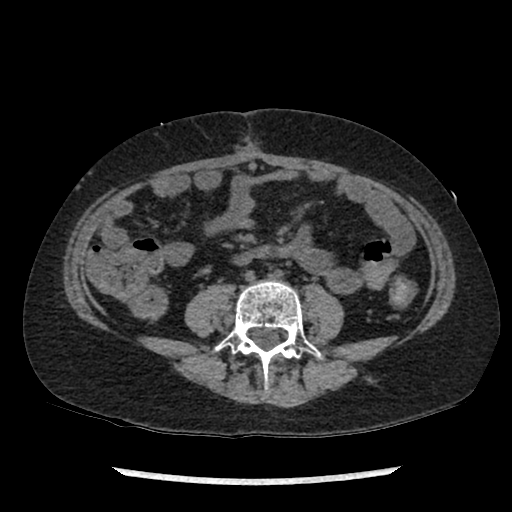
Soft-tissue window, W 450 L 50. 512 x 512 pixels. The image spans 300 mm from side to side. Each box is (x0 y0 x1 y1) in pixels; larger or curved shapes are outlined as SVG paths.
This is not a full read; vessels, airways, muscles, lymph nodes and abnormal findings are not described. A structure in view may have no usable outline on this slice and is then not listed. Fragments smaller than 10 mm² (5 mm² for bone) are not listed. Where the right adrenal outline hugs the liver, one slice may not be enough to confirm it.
CT, axial slice, boy, 10 years old.
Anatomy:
- Small intestine: outline M121 200H128L131 202L132 208L126 213L118 216L113 221V224L117 227L124 228L128 232L129 237L126 241L115 248H111L104 243L100 235L96 231V228L99 222L108 211Z; (151 174 189 197); (164 242 194 267); (193 170 222 191); outline M281 169L296 171L299 173V176L296 178L255 183L250 187L249 195L255 201V205L249 214L255 221L251 229L237 228L211 237L206 235L204 221L208 218L218 216L226 210L232 178L236 174L257 176Z; outline M307 168L363 178L373 188L385 193L410 222L415 245L408 253L399 256L398 264L379 289L363 284L354 292H334L320 275L307 272L289 257H253L243 266L229 261L236 254L259 245H286L294 238L300 224L310 220L311 244L335 254L339 266L355 270L362 246L371 239L388 235L371 220L361 202L352 201L344 193L335 194V180H311L306 174Z
- Large intestine: outline M141 237L156 239L164 256L163 270L149 277V281L161 287L168 298L167 311L157 320L136 317L123 302L95 288L85 272V256L91 245L100 244L115 251Z; (388 273 418 309)
- Urinary bladder: (249 162 256 169)
- Bones: outline M266 282L282 284L296 293L301 311V330L305 339L319 352V355L304 352L292 357L276 353L269 360L267 376L264 374L262 360L256 352L243 353L235 350L230 343L216 349V346L225 342L234 333L238 302L243 292Z with a hole M253 325L280 326L287 332V336L277 348L265 350L255 345L244 333L246 328Z
- Skin surface: outline M264 108L318 112L367 126L406 149L452 193L479 244L499 310L497 337L473 388L457 404L425 417L382 429L326 437H215L161 433L85 411L57 398L42 383L30 363L24 344L22 317L26 287L36 254L71 190L107 152L144 130L197 114Z